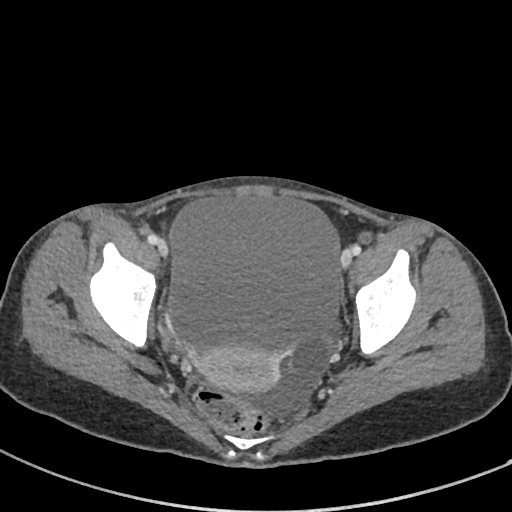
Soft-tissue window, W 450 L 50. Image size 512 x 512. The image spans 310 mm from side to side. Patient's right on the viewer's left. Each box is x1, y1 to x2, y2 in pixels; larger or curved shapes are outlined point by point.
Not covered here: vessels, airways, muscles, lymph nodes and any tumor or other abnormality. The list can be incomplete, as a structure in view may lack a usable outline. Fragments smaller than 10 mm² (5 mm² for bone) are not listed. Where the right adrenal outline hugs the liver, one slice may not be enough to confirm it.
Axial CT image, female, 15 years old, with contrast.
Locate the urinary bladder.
Outline [209, 196, 289, 197, 305, 200, 319, 208, 338, 237, 340, 297, 335, 318, 276, 351, 240, 344, 198, 351, 183, 341, 172, 329, 168, 314, 170, 229, 176, 214, 185, 204].
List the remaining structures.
Gonads (ovaries): x1=164 y1=336 x2=178 y2=352; x1=290 y1=335 x2=331 y2=376
Rectum: outline [201, 388, 217, 390, 252, 402, 267, 415, 269, 419, 268, 429, 263, 434, 255, 436, 232, 435, 218, 431, 201, 415, 193, 402, 194, 394]
Uterus and cervix: outline [236, 345, 276, 357, 279, 374, 276, 383, 270, 389, 256, 394, 230, 392, 215, 387, 202, 376, 196, 365, 196, 359, 200, 355]
Bones: outline [108, 243, 112, 243, 122, 257, 154, 277, 155, 289, 148, 313, 146, 338, 141, 346, 114, 331, 91, 298, 90, 281, 103, 264, 103, 249]; outline [227, 435, 243, 439, 267, 439, 255, 443, 249, 447, 241, 448, 227, 439, 225, 437]; x1=229 y1=451 x2=234 y2=455; x1=257 y1=453 x2=261 y2=457; outline [400, 249, 406, 251, 409, 257, 408, 277, 415, 291, 413, 307, 407, 321, 393, 338, 371, 353, 365, 353, 360, 346, 356, 295, 362, 287, 388, 270]
Skin surface: outline [230, 176, 271, 176, 305, 182, 382, 210, 427, 220, 457, 239, 489, 276, 510, 319, 510, 393, 480, 419, 427, 441, 360, 457, 255, 471, 220, 467, 114, 443, 33, 411, 1, 392, 1, 287, 17, 254, 39, 229, 83, 206, 142, 200, 182, 186]